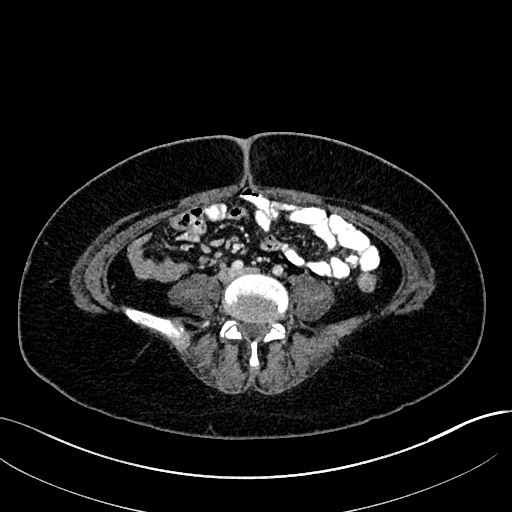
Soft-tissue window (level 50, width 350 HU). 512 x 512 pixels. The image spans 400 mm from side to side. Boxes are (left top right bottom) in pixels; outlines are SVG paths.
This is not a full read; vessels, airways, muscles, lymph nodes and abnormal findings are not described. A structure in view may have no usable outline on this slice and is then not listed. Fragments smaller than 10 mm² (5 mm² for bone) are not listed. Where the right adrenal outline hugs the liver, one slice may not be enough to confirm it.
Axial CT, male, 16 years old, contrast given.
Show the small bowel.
Outline M149 232L152 233L151 236L141 247L144 258L147 260L150 259L154 262H160L167 255L173 263H157L149 272L147 278L141 279L135 276L126 249L129 243Z; outline M218 203H223L228 208H231L234 205H239L246 209L248 215L247 217L240 219L223 218L214 221H206L205 233L199 236L198 241L176 239V237L184 231L181 229H174L170 226L169 218L171 216L196 205Z; (209 239 223 246); outline M248 186L271 200L302 207H316L323 209L328 216L333 214L343 218L363 233L376 248L378 265L370 271H363L356 266L347 276L334 278L294 264L279 249H262L260 241L272 234L279 242L288 243L308 262L329 261L333 256L343 260L356 253L352 248L338 245L328 251L326 242L308 224L285 219L286 212L283 210L271 223L269 230L265 231L255 219L256 205L239 196Z.
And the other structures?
- Large bowel: (150 263 191 282); (199 256 208 263); (357 272 376 292)
- Bone: outline M127 310L141 312L156 318L167 320L172 327L178 332V335L174 333L168 334L155 327L143 323L140 320L135 321L128 315Z; (220 321 241 338); outline M250 274H258L272 278L282 286L287 296V305L282 312L278 310V305L271 298L265 297L262 294L255 293L251 290L248 293H238L236 295V300H232L231 303H228L226 301L225 294L230 284L239 277Z; (250 342 257 365); outline M277 323L283 327L284 336L282 338L271 339L266 341L264 338L272 329L273 324Z
- Body surface (skin): outline M264 132L312 134L370 152L420 180L449 207L475 251L485 289L483 332L469 364L434 395L388 417L323 435L250 441L185 437L114 419L75 403L39 377L28 366L20 349L18 295L30 251L58 207L95 176L149 148L199 136L222 134L244 138Z